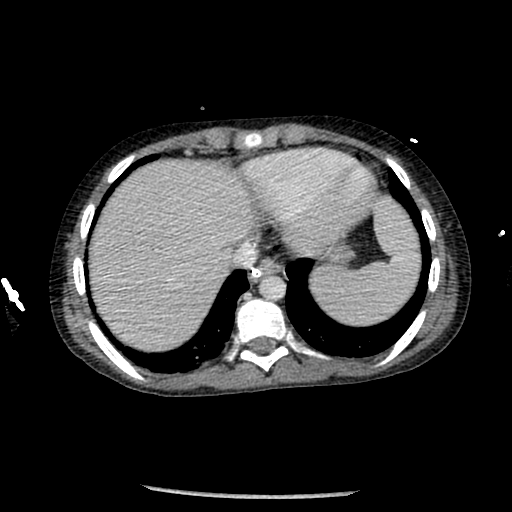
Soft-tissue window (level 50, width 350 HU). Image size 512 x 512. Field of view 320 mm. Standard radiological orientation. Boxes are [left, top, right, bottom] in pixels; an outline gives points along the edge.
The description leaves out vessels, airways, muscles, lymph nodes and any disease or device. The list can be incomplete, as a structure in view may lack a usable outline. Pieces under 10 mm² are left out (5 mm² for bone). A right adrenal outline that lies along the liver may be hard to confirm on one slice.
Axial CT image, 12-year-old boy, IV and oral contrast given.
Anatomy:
[{"structure": "spinal canal", "location": ["outline 261,336 265,336 271,340 273,346 270,350 265,352 253,350 253,342"]},
{"structure": "right lung", "location": ["outline 236,270 245,272 248,287 235,301 233,325 229,337 216,355 203,359 196,356 195,364 185,371 153,371 139,365 125,353 125,349 129,348 143,354 164,354 186,344 200,330 222,286"]},
{"structure": "left lung", "location": ["outline 390,172 411,197 427,239 430,260 423,300 406,329 384,349 361,356 327,353 311,345 288,316 286,290 290,279 286,272 287,266 298,261 309,263 305,286 307,292 321,312 341,326 370,328 393,318 416,292 424,262 420,233 406,207 390,191"]},
{"structure": "heart", "location": ["outline 303,145 338,146 367,158 379,169 382,187 373,196 367,217 322,255 313,258 269,255 261,250 265,230 262,209 238,164"]},
{"structure": "esophagus", "location": ["outline 264,259 274,260 278,262 281,266 281,269 278,272 270,274 251,284 248,276 251,269 258,261"]},
{"structure": "liver", "location": ["outline 170,158 208,160 236,168 252,192 260,222 252,235 231,248 229,273 193,334 170,349 143,351 122,343 104,323 90,287 88,257 100,214 119,184 138,167"]},
{"structure": "spleen", "location": ["outline 383,192 401,204 415,226 421,251 419,279 407,301 388,318 365,326 343,323 331,317 314,299 307,286 308,276 315,266 322,263 358,270 370,262 386,263 391,259 378,243 373,223 372,205"]},
{"structure": "stomach", "location": ["outline 340,241 344,242 351,249 352,255 350,258 344,261 330,261 328,259 328,256"]},
{"structure": "bones", "location": ["outline 76,258 78,258 81,261 83,269 84,291 81,294 76,288 73,275 73,263", "outline 91,204 94,208 93,215 88,230 85,236 82,237 80,233 82,217 86,208", "outline 90,322 97,327 112,347 134,369 142,378 141,379 131,376 125,372 108,357 94,339 89,328", "[108, 156, 133, 181]", "outline 252,300 261,300 275,305 280,310 285,331 279,338 264,334 257,335 246,341 241,341 238,349 234,352 233,358 229,360 226,357 228,351 233,345 234,339 240,333 238,326 238,314 240,309", "outline 281,346 284,347 288,352 275,360 267,370 265,370 261,366 250,360 243,359 240,356 243,351 247,350 259,357 264,357 268,356", "[246, 134, 260, 145]", "outline 289,332 297,342 313,352 318,352 322,356 316,357 307,353 297,351 289,343 286,337", "outline 422,312 425,313 423,321 411,340 395,356 386,362 382,363 392,352 399,339", "[387, 159, 409, 187]", "[422, 210, 435, 239]", "outline 436,258 439,263 439,276 435,289 431,290 429,287 428,279 432,262"]},
{"structure": "skin surface", "location": ["outline 313,114 365,122 404,142 432,172 447,195 467,243 471,290 463,323 440,352 408,371 360,383 203,397 167,397 130,389 97,372 68,348 56,328 50,308 52,253 72,194 106,152 137,132 164,124"]}]